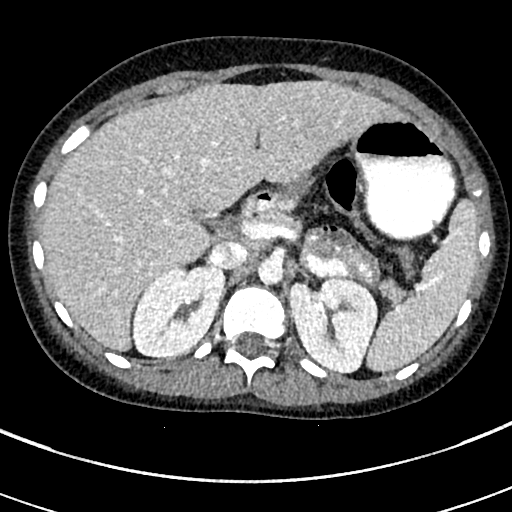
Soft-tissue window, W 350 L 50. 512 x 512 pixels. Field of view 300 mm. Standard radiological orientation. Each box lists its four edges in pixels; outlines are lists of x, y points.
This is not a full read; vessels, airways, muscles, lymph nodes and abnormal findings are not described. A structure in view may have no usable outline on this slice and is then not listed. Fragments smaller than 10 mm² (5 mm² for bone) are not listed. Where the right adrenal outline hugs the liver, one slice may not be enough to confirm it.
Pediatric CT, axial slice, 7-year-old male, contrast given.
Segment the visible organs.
Spinal canal: left=235, top=332, right=266, bottom=357. The liver is at outline (296, 80) (337, 82) (384, 100) (408, 117) (370, 120) (300, 176) (281, 183) (266, 179) (255, 183) (228, 207) (204, 222) (210, 245) (202, 255) (186, 264) (165, 267) (140, 290) (129, 318) (129, 350) (116, 351) (92, 337) (58, 297) (44, 254) (42, 213) (48, 187) (61, 163) (97, 128) (133, 108) (176, 98) (210, 84) (263, 85). Spleen at outline (464, 197) (472, 199) (475, 207) (477, 257) (471, 283) (460, 307) (438, 339) (417, 358) (395, 369) (370, 369) (366, 358) (381, 319) (410, 296) (424, 264) (447, 235) (455, 206). Stomach: outline (311, 174) (316, 175) (315, 180) (299, 203) (293, 209) (282, 209) (278, 204) (277, 200) (278, 190) (286, 184) (295, 182); outline (388, 119) (405, 119) (419, 124) (449, 158) (457, 176) (456, 191) (442, 222) (428, 233) (408, 240) (386, 237) (366, 219) (362, 179) (349, 149) (351, 140) (362, 128). Pancreas at outline (241, 232) (250, 238) (261, 238) (269, 240) (271, 244) (270, 248) (260, 250) (248, 247) (240, 237); outline (265, 211) (278, 211) (294, 216) (302, 221) (302, 228) (299, 232) (297, 232) (289, 228) (270, 223) (251, 223) (248, 221) (253, 215); left=378, top=276, right=407, bottom=302. Duodenum: left=241, top=188, right=277, bottom=218. Small intestine: outline (321, 223) (333, 223) (341, 226) (377, 258) (380, 264) (380, 274) (376, 292) (352, 277) (318, 276) (302, 264) (299, 257) (306, 232) (311, 226). Large intestine: outline (343, 156) (352, 158) (357, 168) (359, 175) (357, 208) (363, 222) (382, 240) (408, 244) (414, 248) (417, 258) (417, 273) (413, 281) (408, 282) (406, 280) (398, 258) (393, 252) (372, 246) (356, 229) (350, 219) (336, 211) (328, 201) (322, 186) (323, 174) (335, 159). Left adrenal gland: left=285, top=259, right=313, bottom=280. Right kidney: outline (199, 266) (219, 268) (225, 275) (209, 327) (195, 345) (182, 353) (164, 357) (144, 355) (137, 349) (133, 336) (134, 311) (142, 293) (158, 275) (170, 268) (192, 269). Left kidney at outline (329, 279) (348, 279) (362, 285) (377, 305) (377, 320) (365, 353) (358, 368) (350, 373) (334, 371) (318, 363) (302, 344) (294, 322) (291, 286) (300, 282) (318, 292) (321, 284). Bones: left=33, top=242, right=43, bottom=268; left=34, top=182, right=46, bottom=206; left=55, top=302, right=72, bottom=326; outline (82, 126) (84, 126) (87, 129) (89, 133) (88, 135) (71, 150) (64, 153) (62, 152) (62, 148) (65, 142) (74, 132); left=106, top=353, right=129, bottom=367; left=195, top=342, right=211, bottom=357; left=223, top=287, right=284, bottom=341; outline (229, 349) (234, 350) (248, 360) (253, 360) (260, 356) (268, 357) (273, 361) (274, 365) (272, 367) (268, 367) (265, 365) (260, 366) (255, 370) (248, 382) (248, 377) (244, 369) (239, 364) (234, 361) (225, 361); left=301, top=359, right=326, bottom=377; left=396, top=363, right=417, bottom=379; left=456, top=300, right=470, bottom=325; left=474, top=190, right=480, bottom=195; left=479, top=232, right=489, bottom=255. Skin surface: outline (207, 36) (315, 38) (381, 50) (407, 62) (434, 81) (457, 105) (479, 137) (495, 166) (510, 206) (510, 271) (481, 344) (469, 361) (429, 396) (394, 411) (350, 419) (292, 419) (233, 411) (154, 409) (117, 401) (88, 389) (64, 373) (38, 343) (16, 292) (8, 250) (10, 199) (24, 157) (56, 113) (116, 64) (161, 44).